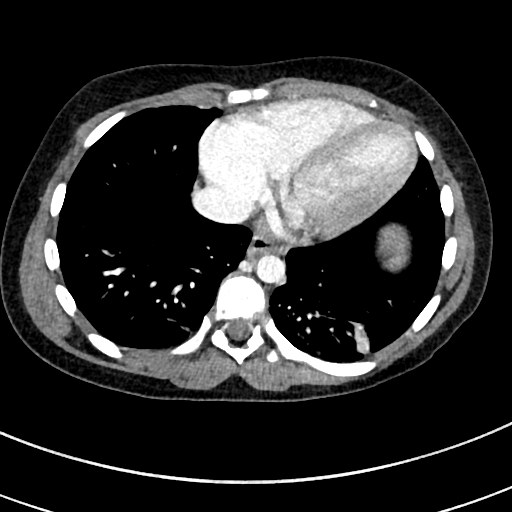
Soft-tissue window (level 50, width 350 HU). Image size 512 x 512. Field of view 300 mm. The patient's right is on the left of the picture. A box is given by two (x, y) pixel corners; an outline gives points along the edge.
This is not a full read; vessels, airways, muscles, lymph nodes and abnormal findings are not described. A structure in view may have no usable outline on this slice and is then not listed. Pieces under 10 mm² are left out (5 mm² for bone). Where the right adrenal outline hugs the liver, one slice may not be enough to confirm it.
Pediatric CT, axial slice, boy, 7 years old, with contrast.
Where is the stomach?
Outline (386, 238) (392, 238) (397, 240) (399, 243) (398, 249) (394, 254) (387, 259) (380, 262) (376, 262) (372, 258) (372, 252) (375, 246) (381, 240); 1.7 cm².
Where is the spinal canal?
Outline (234, 318) (244, 318) (249, 322) (251, 330) (249, 336) (246, 339) (235, 341) (228, 336) (227, 326) (229, 322).
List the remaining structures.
- Right lung: outline (169, 106) (217, 111) (197, 140) (197, 167) (187, 198) (191, 208) (203, 218) (217, 224) (242, 226) (251, 236) (243, 256) (219, 280) (213, 302) (195, 327) (169, 315) (165, 317) (186, 334) (183, 339) (161, 347) (136, 347) (105, 335) (78, 306) (66, 284) (60, 263) (58, 225) (66, 190) (84, 155) (125, 118) (149, 108) with a hole (100, 247) (116, 255) (110, 258) (98, 249) with a hole (118, 265) (130, 268) (119, 276) (105, 278) (99, 272) with a hole (111, 281) (116, 285) (101, 299) (100, 296) with a hole (180, 282) (184, 287) (178, 295) (186, 304) (184, 310) (174, 304) (169, 295) (169, 291) with a hole (156, 297) (168, 302) (167, 310) (153, 301); 102.7 cm²
- Heart: outline (300, 96) (348, 100) (406, 127) (415, 140) (418, 155) (415, 168) (402, 187) (360, 223) (329, 240) (305, 246) (289, 244) (254, 225) (217, 222) (199, 213) (191, 203) (191, 192) (198, 170) (199, 141) (208, 125) (239, 106); 87.9 cm²
- Esophagus: outline (257, 233) (265, 234) (276, 240) (279, 245) (278, 251) (276, 253) (270, 253) (260, 257) (253, 257) (248, 255) (248, 247); 2.0 cm²
- Left lung: outline (422, 158) (431, 171) (443, 216) (441, 260) (427, 302) (394, 339) (378, 349) (373, 349) (366, 325) (361, 321) (331, 315) (328, 309) (324, 313) (315, 308) (292, 311) (286, 316) (295, 319) (295, 335) (303, 343) (302, 347) (296, 346) (278, 328) (270, 310) (282, 306) (279, 302) (273, 305) (270, 299) (288, 282) (288, 253) (293, 249) (314, 248) (337, 240) (371, 222) (406, 185) with a hole (391, 217) (406, 219) (417, 235) (416, 261) (407, 274) (398, 278) (378, 275) (367, 254) (374, 225); outline (313, 319) (324, 319) (331, 321) (333, 323) (327, 328) (327, 339) (319, 337) (314, 333) (310, 324); outline (338, 326) (342, 326) (343, 332) (353, 341) (355, 345) (353, 351) (356, 354) (358, 354) (357, 358) (338, 358) (335, 355) (335, 345) (342, 346) (344, 344) (336, 334) (336, 328); 51.9 cm²
- Liver: outline (388, 221) (397, 221) (405, 225) (410, 233) (409, 238) (407, 240) (402, 240) (395, 235) (387, 235) (376, 240) (375, 233) (377, 229) (382, 224); 1.7 cm²
- Spleen: outline (406, 250) (409, 250) (413, 253) (413, 260) (405, 270) (394, 276) (385, 275) (379, 270) (379, 264); 2.0 cm²
- Bones: outline (49, 239) (55, 243) (59, 259) (57, 267) (53, 269) (50, 269) (48, 267) (44, 254) (44, 246) (46, 241); outline (60, 184) (63, 184) (65, 186) (63, 201) (58, 212) (55, 215) (52, 215) (50, 211) (52, 196) (55, 189); outline (58, 285) (64, 287) (73, 299) (75, 309) (72, 315) (69, 314) (63, 308) (57, 298) (55, 290); outline (120, 112) (124, 114) (122, 117) (100, 137) (90, 145) (87, 146) (84, 144) (86, 139) (93, 130) (105, 120); outline (90, 334) (101, 336) (110, 341) (118, 349) (120, 356) (114, 357) (108, 355) (97, 348) (90, 340); outline (205, 317) (207, 317) (209, 320) (209, 327) (203, 334) (203, 337) (199, 344) (191, 351) (185, 353) (174, 353) (173, 351) (175, 349) (190, 340) (198, 333); outline (256, 326) (259, 326) (259, 334) (263, 342) (247, 355) (242, 360) (241, 363) (239, 363) (233, 356) (224, 349) (217, 346) (212, 341) (212, 336) (216, 330) (221, 330) (227, 340) (227, 344) (231, 348) (246, 349) (249, 346) (247, 342) (252, 336) (253, 329); outline (239, 277) (252, 279) (259, 285) (263, 292) (263, 308) (260, 311) (254, 312) (251, 317) (247, 318) (242, 316) (217, 318) (216, 305) (220, 290) (228, 280); outline (257, 89) (263, 89) (267, 93) (264, 96) (257, 99) (252, 96) (245, 101) (233, 102) (229, 100) (229, 95) (231, 92) (246, 90) (251, 93); outline (270, 320) (272, 321) (275, 328) (295, 348) (314, 358) (325, 362) (338, 364) (372, 362) (374, 365) (366, 372) (358, 375) (337, 376) (324, 372) (305, 361) (287, 358) (282, 354) (277, 343) (266, 330) (265, 326); (267, 351)-(277, 361); (370, 100)-(376, 106); outline (435, 296) (439, 296) (439, 301) (435, 310) (425, 324) (418, 330) (415, 330) (413, 328) (415, 320) (432, 298); (415, 132)-(433, 159); outline (445, 185) (449, 187) (453, 199) (453, 209) (449, 215) (445, 214) (440, 202) (441, 191); outline (450, 238) (454, 238) (456, 241) (456, 252) (453, 263) (448, 268) (446, 268) (442, 263) (442, 255) (445, 244)
- Skin surface: outline (307, 56) (360, 58) (402, 72) (442, 106) (467, 142) (487, 190) (493, 241) (483, 295) (452, 336) (419, 366) (373, 387) (333, 397) (276, 403) (140, 397) (68, 375) (31, 351) (1, 308) (1, 228) (42, 138) (71, 97) (99, 76) (136, 66) (163, 63) (253, 64)